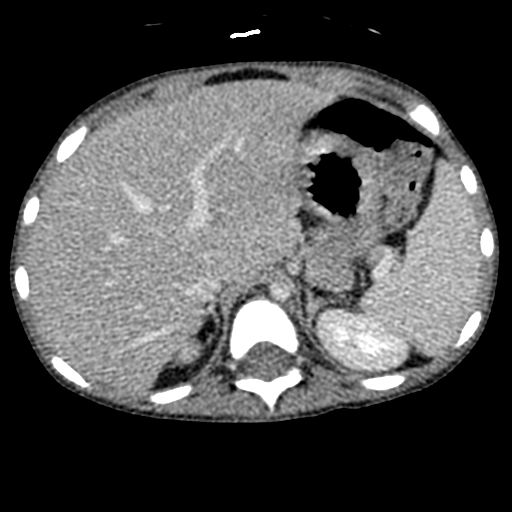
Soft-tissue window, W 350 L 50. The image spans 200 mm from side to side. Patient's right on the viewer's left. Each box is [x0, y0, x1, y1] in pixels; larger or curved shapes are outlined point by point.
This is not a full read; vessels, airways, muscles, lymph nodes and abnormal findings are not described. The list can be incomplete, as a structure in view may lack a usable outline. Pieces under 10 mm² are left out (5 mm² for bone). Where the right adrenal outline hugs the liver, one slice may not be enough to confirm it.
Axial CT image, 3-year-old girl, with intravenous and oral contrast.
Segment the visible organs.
[{"structure": "vertebral canal", "location": ["[246, 347, 285, 378]"]},
{"structure": "liver", "location": ["outline 249,81 284,82 314,88 325,94 299,124 287,159 285,191 292,230 288,254 273,266 237,277 222,286 203,308 199,326 172,353 148,385 125,389 93,379 51,347 33,308 27,247 32,226 50,184 96,132 124,114 172,96"], "area": "area 88.7 cm²"},
{"structure": "spleen", "location": ["outline 440,158 455,171 471,204 479,263 471,304 454,340 441,353 426,356 392,327 362,310 358,302 403,261 409,238 432,196 436,163"], "area": "area 18.9 cm²"},
{"structure": "stomach", "location": ["outline 332,141 347,144 368,158 377,175 381,201 377,226 360,258 355,281 348,290 340,293 321,290 305,276 304,255 292,214 290,194 292,168 298,153 310,144"], "area": "area 16.3 cm²"},
{"structure": "small bowel", "location": ["outline 346,95 373,100 399,115 397,132 383,152 375,153 319,123 316,113 320,107 330,100"], "area": "area 5.0 cm²"},
{"structure": "large bowel", "location": ["outline 404,123 413,125 427,134 435,143 436,149 417,210 405,224 390,230 385,226 385,200 379,163 391,151 397,132"], "area": "area 6.1 cm²"},
{"structure": "right adrenal", "location": ["[207, 306, 218, 331]"]},
{"structure": "left adrenal", "location": ["[305, 292, 332, 326]"]},
{"structure": "right kidney", "location": ["[174, 340, 200, 365]"]},
{"structure": "left kidney", "location": ["outline 329,308 347,310 382,324 408,345 410,349 408,356 394,368 375,372 355,369 340,363 323,349 315,332 318,315"], "area": "area 6.4 cm²"},
{"structure": "bone", "location": ["[15, 268, 28, 297]", "[23, 198, 39, 222]", "[52, 357, 87, 386]", "[57, 127, 85, 161]", "[152, 386, 189, 403]", "outline 257,300 266,300 283,311 293,327 297,342 295,350 289,351 271,341 261,340 254,343 240,357 234,357 230,344 234,321 237,314 246,304", "outline 294,370 297,371 300,376 300,379 292,386 288,386 282,390 276,397 271,408 268,407 268,404 258,393 242,389 238,387 236,384 236,382 240,380 250,378 270,382 276,378 286,376", "[364, 375, 403, 389]", "[410, 105, 438, 133]", "[457, 312, 480, 345]", "[460, 166, 476, 192]", "[480, 229, 493, 255]"]},
{"structure": "body surface (skin)", "location": ["outline 240,60 335,60 392,76 420,92 433,104 471,157 483,181 497,226 497,285 487,322 477,342 438,381 383,403 301,419 271,423 198,423 134,415 85,399 61,385 36,356 12,297 10,250 26,189 56,139 85,108 125,84 168,70"]}]